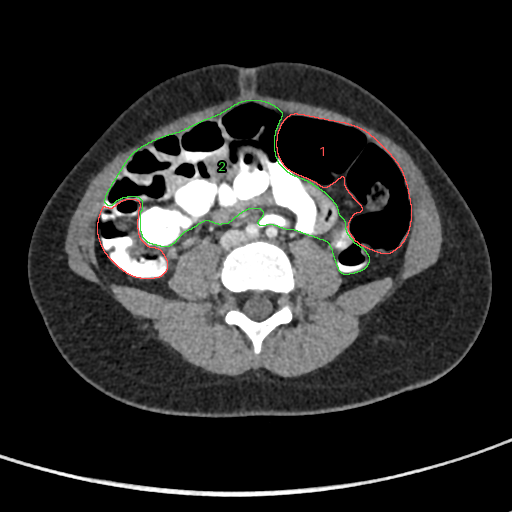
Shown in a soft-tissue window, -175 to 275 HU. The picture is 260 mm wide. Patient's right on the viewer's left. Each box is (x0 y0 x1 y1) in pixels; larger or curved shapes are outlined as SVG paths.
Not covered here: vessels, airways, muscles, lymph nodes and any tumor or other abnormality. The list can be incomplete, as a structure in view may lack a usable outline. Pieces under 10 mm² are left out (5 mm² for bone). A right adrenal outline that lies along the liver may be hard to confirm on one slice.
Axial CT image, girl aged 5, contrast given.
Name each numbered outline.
1: large intestine
2: small intestine
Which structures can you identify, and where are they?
Large intestine: outline M125 199L139 201L137 220L139 236L148 246L160 249L167 260V269L159 277L140 278L126 273L107 256L100 244L97 222L102 207L111 208Z; outline M294 113L357 126L373 136L395 159L403 172L411 204L409 230L399 247L390 253H380L354 240L347 226L352 215L362 208L346 189L342 176L322 187L283 165L277 153V133L283 120Z
Small intestine: outline M245 100L265 101L282 112L274 136L278 162L288 172L312 183L333 200L345 221L347 233L369 256L364 269L341 273L326 241L293 229L272 224L259 225L257 222L263 214L259 208H249L228 223L205 220L185 231L171 245L160 246L142 237V201L138 197H123L112 205L104 202L122 166L138 148Z
Bones: outline M256 242L274 246L287 258L293 276V285L288 291L269 289L234 291L223 283L222 269L228 255L241 246Z; outline M284 308H287L289 310L291 314L290 319L287 322L276 326L262 340L261 345L257 350L254 348L249 336L239 326L228 322L226 319L228 313L236 311L255 322H261Z
Skin surface: outline M269 62L310 64L348 78L389 107L434 156L471 210L487 247L491 297L479 334L463 358L435 381L389 399L345 411L297 416L185 417L143 411L115 401L86 384L72 370L44 327L28 279V252L38 219L78 160L116 117L147 90L174 75L202 66H250Z